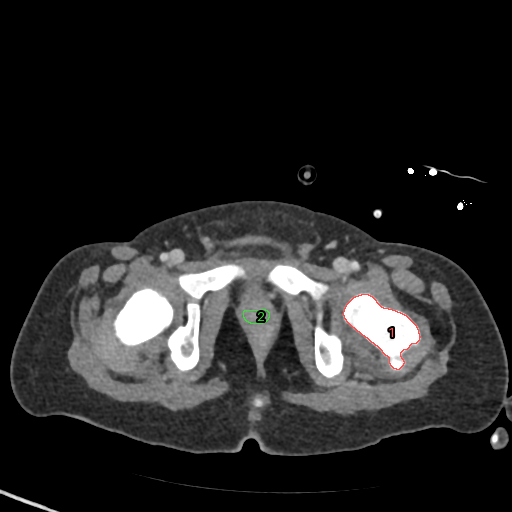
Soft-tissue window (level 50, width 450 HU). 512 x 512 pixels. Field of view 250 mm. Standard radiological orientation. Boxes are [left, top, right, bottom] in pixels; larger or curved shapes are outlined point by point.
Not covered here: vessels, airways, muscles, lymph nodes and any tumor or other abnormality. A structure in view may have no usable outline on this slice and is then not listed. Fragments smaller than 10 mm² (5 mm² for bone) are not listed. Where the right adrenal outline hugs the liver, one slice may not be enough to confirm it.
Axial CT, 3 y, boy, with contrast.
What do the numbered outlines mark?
1: left proximal femur
2: prostate
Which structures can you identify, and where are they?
- Urinary bladder: [240, 281, 267, 308]
- Rectum: [250, 325, 272, 351]
- Prostate: [243, 309, 269, 323]
- Right proximal femur: [114, 289, 172, 344]
- Left proximal femur: outline 361,294 372,296 384,308 406,315 416,325 420,336 419,340 400,353 404,363 399,369 393,368 389,363 389,358 344,318 343,311 346,304 353,297
- Other bones: [168, 304, 199, 370]; outline 221,266 236,266 241,270 241,273 235,276 219,289 209,289 199,297 192,296 180,284 180,278 182,276 188,274 202,273; [254, 398, 262, 406]; outline 277,266 290,266 295,268 314,282 322,285 324,287 324,290 318,296 314,296 306,290 302,290 297,293 290,293 284,290 270,278 271,272; [314, 328, 343, 377]
- Skin surface: outline 246,200 271,200 309,208 344,220 382,240 424,248 454,262 481,293 510,355 507,393 511,394 510,440 500,443 484,433 435,428 396,435 359,449 318,455 277,455 252,445 223,453 192,453 137,441 70,417 37,415 20,404 10,379 14,345 46,276 68,253 88,244 124,240 185,212